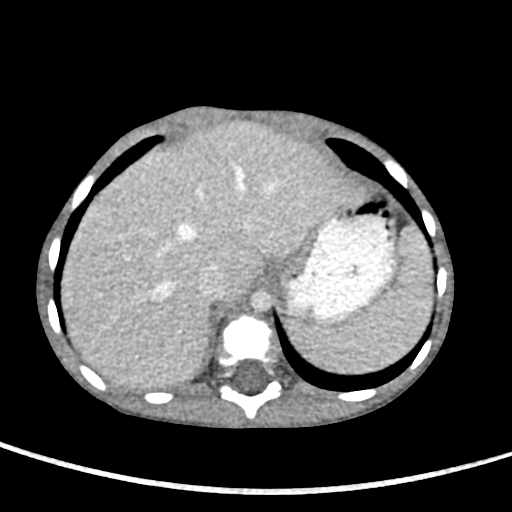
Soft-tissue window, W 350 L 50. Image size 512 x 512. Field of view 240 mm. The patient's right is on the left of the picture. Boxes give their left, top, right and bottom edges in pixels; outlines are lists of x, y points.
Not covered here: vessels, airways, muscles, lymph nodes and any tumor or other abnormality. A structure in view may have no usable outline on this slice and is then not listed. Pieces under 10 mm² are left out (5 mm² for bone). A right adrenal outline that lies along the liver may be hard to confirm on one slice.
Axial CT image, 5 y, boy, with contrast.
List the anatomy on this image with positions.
| Structure | Location |
|---|---|
| Liver | outline (234, 118) (265, 122) (300, 135) (350, 173) (363, 186) (365, 193) (320, 219) (291, 255) (267, 257) (262, 274) (243, 296) (232, 301) (211, 303) (205, 354) (190, 379) (161, 390) (132, 392) (115, 387) (78, 357) (66, 325) (61, 282) (74, 237) (96, 196) (149, 152) (190, 130) |
| Right lung | outline (82, 208) (83, 209) (77, 220) (75, 228) (69, 238) (69, 241) (63, 254) (63, 243) (70, 222) (77, 212); outline (149, 142) (152, 143) (145, 150) (115, 173) (107, 182) (99, 188) (97, 188) (99, 182) (117, 162) |
| Vertebral canal | left=232, top=359, right=269, bottom=394 |
| Spleen | outline (409, 223) (422, 234) (432, 264) (432, 309) (420, 338) (392, 363) (375, 371) (339, 373) (310, 362) (297, 350) (280, 318) (330, 329) (357, 317) (393, 288) (401, 263) (400, 234) |
| Stomach | outline (368, 195) (384, 199) (398, 215) (399, 264) (390, 289) (360, 313) (334, 327) (321, 327) (285, 316) (282, 313) (280, 277) (290, 258) (321, 220) |
| Left lung | outline (284, 341) (292, 352) (310, 368) (323, 374) (338, 378) (365, 378) (386, 372) (401, 364) (406, 359) (409, 361) (396, 375) (378, 385) (362, 387) (360, 389) (331, 389) (328, 387) (322, 387) (309, 381) (296, 370) (284, 351); outline (332, 141) (343, 142) (352, 146) (379, 165) (393, 182) (401, 189) (413, 207) (417, 216) (388, 186) (380, 180) (347, 163) (339, 152) (331, 145) (330, 142) |
| Bone | left=48, top=300, right=59, bottom=332; left=49, top=239, right=59, bottom=268; left=72, top=176, right=93, bottom=207; left=80, top=366, right=104, bottom=389; left=145, top=392, right=171, bottom=403; left=220, top=318, right=270, bottom=364; outline (274, 381) (277, 382) (280, 386) (278, 390) (279, 395) (274, 398) (268, 399) (260, 405) (255, 411) (253, 417) (251, 418) (246, 415) (244, 409) (241, 406) (233, 401) (224, 399) (221, 396) (221, 389) (224, 386) (227, 386) (239, 394) (245, 396) (256, 396) (262, 393) (267, 388) (268, 385); left=339, top=390, right=374, bottom=401; left=385, top=161, right=407, bottom=186; left=411, top=341, right=430, bottom=368; left=422, top=211, right=435, bottom=235; left=437, top=268, right=446, bottom=295 |
| Body surface (skin) | outline (202, 105) (294, 110) (333, 121) (388, 152) (405, 169) (429, 203) (441, 226) (451, 259) (454, 284) (451, 314) (444, 338) (431, 361) (386, 404) (353, 419) (314, 427) (232, 431) (183, 429) (141, 421) (109, 407) (79, 385) (60, 363) (46, 336) (37, 297) (39, 259) (51, 228) (80, 182) (118, 140) (160, 116) |